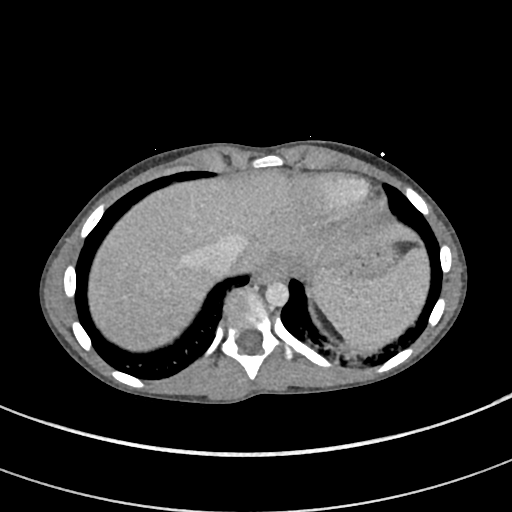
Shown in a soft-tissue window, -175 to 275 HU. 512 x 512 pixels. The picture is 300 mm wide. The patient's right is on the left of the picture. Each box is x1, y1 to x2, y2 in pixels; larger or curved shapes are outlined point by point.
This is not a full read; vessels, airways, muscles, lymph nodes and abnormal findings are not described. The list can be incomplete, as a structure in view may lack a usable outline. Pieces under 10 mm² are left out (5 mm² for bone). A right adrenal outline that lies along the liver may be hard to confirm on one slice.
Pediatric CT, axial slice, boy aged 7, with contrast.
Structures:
[{"structure": "spinal canal", "location": ["outline [245, 328, 255, 329, 261, 335, 260, 345, 253, 350, 243, 349, 238, 343, 238, 336, 240, 332]"]},
{"structure": "right lung", "location": ["outline [181, 172, 208, 175, 174, 180, 149, 192, 114, 222, 95, 250, 86, 287, 87, 310, 93, 325, 107, 342, 125, 352, 137, 355, 156, 352, 180, 340, 216, 285, 231, 278, 246, 277, 247, 280, 242, 284, 232, 283, 224, 291, 213, 338, 202, 353, 171, 375, 147, 379, 117, 369, 95, 349, 78, 316, 76, 265, 86, 238, 115, 202, 135, 188]"]},
{"structure": "left lung", "location": ["outline [293, 280, 297, 281, 303, 288, 307, 314, 315, 329, 313, 332, 306, 331, 300, 337, 294, 335, 285, 327, 282, 322, 281, 316, 282, 309, 290, 298, 289, 286]", "x1=380 y1=352 x2=392 y2=360", "outline [386, 185, 398, 190, 422, 215, 429, 225, 439, 247, 439, 265, 441, 268, 441, 287, 439, 294, 429, 312, 422, 331, 414, 339, 408, 339, 406, 341, 404, 341, 403, 336, 411, 328, 416, 326, 428, 299, 432, 269, 426, 245, 419, 233, 402, 221, 392, 211, 385, 190]"]},
{"structure": "heart", "location": ["outline [314, 171, 346, 172, 374, 182, 382, 190, 387, 203, 383, 222, 370, 233, 344, 242, 324, 241, 308, 233, 290, 209, 285, 181, 295, 174]"]},
{"structure": "esophagus", "location": ["x1=265 y1=264 x2=286 y2=278"]},
{"structure": "liver", "location": ["outline [267, 172, 280, 172, 285, 176, 283, 191, 291, 215, 300, 229, 312, 238, 329, 244, 347, 243, 395, 222, 409, 229, 419, 240, 368, 247, 325, 264, 273, 254, 257, 267, 216, 279, 182, 329, 160, 345, 133, 349, 106, 336, 91, 310, 89, 284, 96, 257, 118, 222, 144, 199, 165, 188]"]},
{"structure": "spleen", "location": ["outline [415, 248, 424, 252, 428, 263, 428, 286, 416, 316, 397, 336, 382, 345, 370, 348, 351, 345, 318, 305, 313, 291, 315, 276, 319, 272, 330, 271, 354, 279, 371, 278, 391, 268]"]},
{"structure": "stomach", "location": ["outline [384, 245, 394, 247, 398, 253, 398, 256, 396, 261, 390, 267, 380, 273, 374, 275, 358, 276, 341, 273, 333, 268, 333, 265, 335, 263, 344, 258, 371, 248]"]},
{"structure": "skeleton", "location": ["outline [70, 266, 73, 268, 75, 273, 75, 289, 73, 294, 69, 296, 66, 294, 64, 289, 64, 274, 68, 267]", "x1=72 y1=322 x2=90 y2=349", "outline [99, 206, 103, 207, 103, 211, 100, 218, 89, 232, 86, 235, 82, 236, 81, 232, 85, 222]", "x1=112 y1=372 x2=142 y2=387", "x1=208 y1=328 x2=222 y2=353", "outline [258, 305, 264, 311, 269, 321, 271, 334, 277, 340, 277, 344, 264, 357, 255, 376, 252, 379, 250, 378, 244, 367, 235, 358, 224, 352, 222, 349, 222, 345, 228, 338, 229, 330, 232, 329, 235, 331, 234, 342, 237, 346, 237, 352, 240, 355, 260, 356, 265, 352, 262, 346, 263, 334, 256, 326, 256, 323, 261, 321, 261, 318, 256, 311]", "x1=254 y1=156 x2=281 y2=167", "outline [278, 318, 283, 327, 293, 337, 313, 350, 329, 364, 327, 366, 318, 365, 287, 344, 275, 331, 274, 325, 276, 319]", "outline [404, 350, 411, 350, 411, 353, 402, 362, 387, 370, 379, 371, 380, 368, 387, 361]", "x1=406 y1=189 x2=427 y2=213", "x1=429 y1=300 x2=444 y2=325", "x1=440 y1=246 x2=451 y2=271"]},
{"structure": "outer skin contour", "location": ["outline [302, 140, 339, 142, 383, 158, 418, 185, 448, 220, 465, 260, 465, 296, 452, 325, 429, 351, 408, 367, 373, 383, 314, 393, 269, 393, 231, 403, 182, 403, 128, 393, 98, 378, 68, 353, 44, 317, 39, 296, 40, 281, 46, 262, 64, 232, 103, 187, 142, 160, 177, 148, 210, 143, 273, 146]"]}]